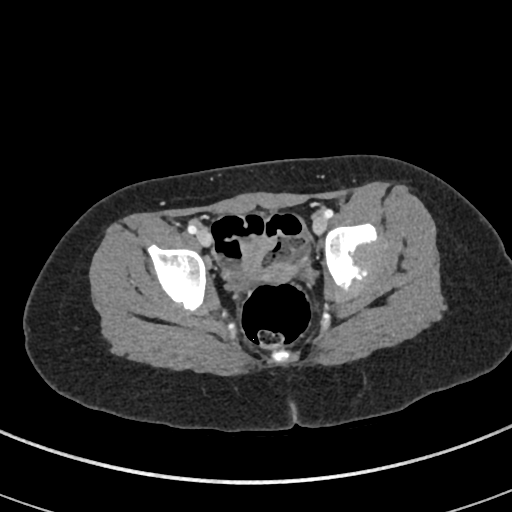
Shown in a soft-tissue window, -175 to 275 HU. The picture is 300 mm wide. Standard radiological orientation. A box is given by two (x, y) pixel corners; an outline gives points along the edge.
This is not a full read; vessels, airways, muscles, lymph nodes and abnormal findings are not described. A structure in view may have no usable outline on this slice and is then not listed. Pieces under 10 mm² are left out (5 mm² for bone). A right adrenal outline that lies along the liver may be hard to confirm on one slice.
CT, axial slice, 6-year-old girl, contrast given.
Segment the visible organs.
The small intestine is at outline (253, 211) (264, 211) (268, 215) (294, 211) (301, 216) (311, 239) (310, 258) (302, 268) (288, 262) (276, 263) (262, 275) (261, 282) (235, 293) (224, 287) (211, 252) (213, 240) (209, 227) (212, 219) (222, 214) (242, 215); 21.0 cm². The rectum is at outline (282, 282) (296, 283) (304, 290) (311, 305) (309, 327) (297, 343) (286, 348) (272, 350) (252, 345) (240, 330) (239, 311) (242, 300) (250, 289) (259, 284); 14.2 cm². Uterus and cervix at (263, 264)-(297, 281); 1.6 cm². Bones: (148, 245)-(205, 309); (275, 352)-(287, 359); (326, 224)-(375, 288). Skin surface at outline (347, 154) (395, 158) (437, 176) (490, 223) (510, 252) (511, 352) (489, 372) (389, 415) (332, 427) (265, 432) (178, 429) (124, 419) (67, 399) (37, 372) (24, 344) (23, 316) (30, 290) (60, 239) (101, 199) (121, 188) (153, 178) (269, 160).